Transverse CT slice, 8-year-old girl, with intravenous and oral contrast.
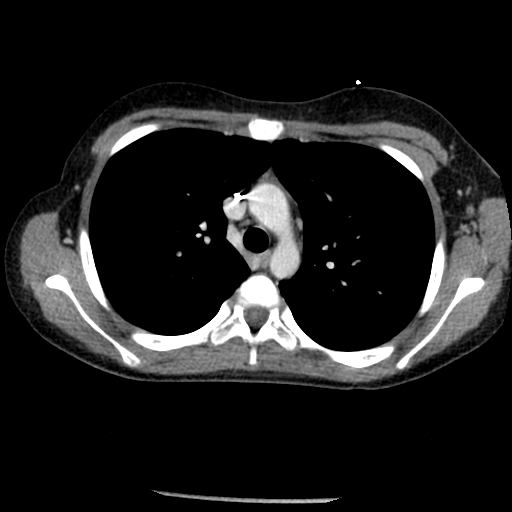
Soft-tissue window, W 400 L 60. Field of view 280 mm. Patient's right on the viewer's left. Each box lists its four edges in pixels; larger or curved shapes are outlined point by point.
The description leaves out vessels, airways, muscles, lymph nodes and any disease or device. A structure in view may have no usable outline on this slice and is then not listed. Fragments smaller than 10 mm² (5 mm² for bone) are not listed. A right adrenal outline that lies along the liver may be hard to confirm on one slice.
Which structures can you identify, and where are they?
- Right lung: outline (178, 128) (265, 142) (269, 146) (270, 165) (221, 201) (226, 220) (225, 239) (243, 259) (249, 273) (208, 321) (186, 333) (166, 334) (129, 321) (109, 299) (92, 251) (90, 210) (100, 176) (115, 154) (145, 136) with a hole (202, 219) (208, 223) (207, 234) (212, 238) (207, 246) (195, 236)
- Spinal canal: left=245, top=308, right=266, bottom=327
- Esophagus: left=259, top=250, right=270, bottom=267
- Left lung: outline (282, 140) (295, 140) (301, 144) (357, 144) (372, 148) (410, 172) (425, 191) (433, 219) (433, 253) (425, 290) (410, 319) (394, 335) (376, 345) (361, 349) (332, 349) (315, 341) (298, 324) (280, 290) (280, 284) (293, 279) (304, 261) (302, 212) (274, 169) (273, 145) with a hole (310, 177) (332, 195) (336, 201) (333, 204) (309, 180) with a hole (328, 259) (336, 265) (332, 270) (325, 266)
- Bones: outline (56, 274) (63, 276) (67, 280) (70, 289) (86, 315) (106, 335) (132, 353) (139, 360) (136, 364) (129, 365) (124, 362) (120, 351) (115, 345) (86, 321) (72, 299) (66, 293) (56, 288) (50, 288) (45, 284) (45, 281) (50, 276); outline (83, 233) (86, 235) (89, 242) (95, 271) (101, 287) (105, 305) (103, 305) (92, 293) (84, 273) (80, 253) (80, 238); outline (147, 125) (153, 125) (156, 128) (128, 143) (118, 150) (112, 152) (111, 150) (113, 146) (123, 135) (133, 129); outline (225, 302) (229, 309) (228, 318) (233, 314) (234, 306) (240, 305) (243, 308) (243, 318) (249, 328) (251, 341) (236, 334) (221, 343) (214, 344) (211, 338) (212, 332) (210, 331) (205, 341) (168, 350) (155, 350) (140, 344) (134, 339) (137, 333) (180, 336) (194, 332) (207, 324) (218, 313); outline (253, 276) (265, 276) (270, 280) (276, 289) (278, 297) (278, 302) (276, 304) (268, 306) (261, 305) (258, 303) (244, 303) (246, 300) (240, 294) (240, 288) (246, 281); outline (257, 119) (278, 122) (281, 124) (282, 129) (272, 139) (255, 138) (252, 136) (250, 132) (249, 124); left=250, top=350, right=255, bottom=363; outline (274, 308) (277, 308) (279, 320) (284, 326) (285, 323) (281, 316) (287, 308) (290, 311) (298, 327) (312, 341) (322, 348) (307, 346) (302, 347) (300, 340) (297, 336) (295, 338) (295, 346) (292, 349) (284, 347) (272, 337) (263, 340) (260, 339) (257, 341) (255, 338) (260, 329) (267, 321) (270, 311); outline (387, 346) (391, 348) (391, 352) (387, 357) (368, 366) (359, 368) (348, 366) (335, 360) (328, 351) (357, 352); outline (383, 146) (389, 146) (394, 148) (410, 158) (419, 168) (421, 172) (421, 177) (417, 176) (384, 150) (382, 147); outline (468, 277) (480, 278) (484, 282) (484, 284) (477, 291) (464, 296) (451, 309) (438, 330) (432, 337) (410, 356) (403, 367) (398, 367) (397, 364) (400, 360) (423, 340) (435, 327) (451, 303) (461, 281) (464, 278); outline (439, 244) (441, 245) (444, 256) (440, 284) (431, 305) (425, 311) (422, 311) (424, 298) (432, 270) (434, 253)
- Skin surface: outline (160, 82) (196, 83) (247, 98) (273, 101) (306, 100) (343, 88) (369, 86) (412, 96) (441, 113) (493, 169) (510, 210) (510, 299) (493, 335) (468, 354) (413, 381) (381, 389) (346, 390) (272, 383) (139, 381) (101, 371) (42, 338) (16, 307) (2, 274) (1, 252) (10, 229) (26, 203) (58, 178) (76, 142) (107, 106) (133, 90)